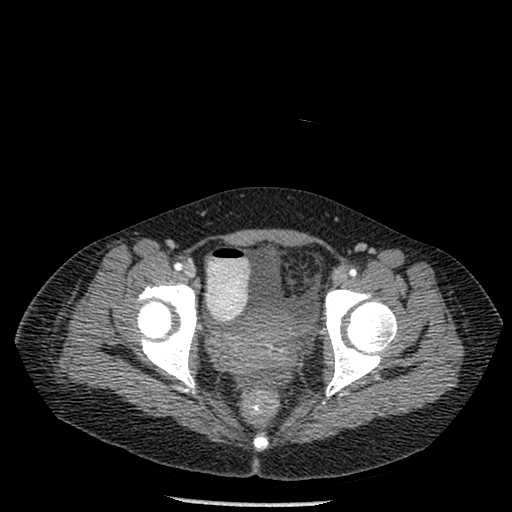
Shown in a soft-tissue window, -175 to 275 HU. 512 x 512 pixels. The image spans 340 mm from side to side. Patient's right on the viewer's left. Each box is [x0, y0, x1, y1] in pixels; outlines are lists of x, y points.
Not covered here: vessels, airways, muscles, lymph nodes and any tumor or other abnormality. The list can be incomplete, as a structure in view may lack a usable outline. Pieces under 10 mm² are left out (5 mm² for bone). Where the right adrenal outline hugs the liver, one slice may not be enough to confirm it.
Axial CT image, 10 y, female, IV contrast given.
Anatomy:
- Head of the right femur: [139, 303, 170, 337]; area 4.0 cm²
- Small bowel: outline 223,245 236,245 248,249 253,255 255,264 252,296 247,314 241,322 229,327 213,323 206,315 203,306 206,256 213,248; area 16.1 cm²
- Uterus with cervix: [206, 336, 264, 372]; area 7.8 cm²
- Large bowel: [234, 353, 293, 387]; outline 274,265 277,267 280,273 283,290 287,296 295,296 304,292 310,287 313,289 312,295 298,308 293,309 288,307 274,293 270,280 270,275; area 9.1 cm²
- Rectum: [240, 386, 279, 429]; area 6.1 cm²
- Bladder: [249, 303, 291, 338]; area 5.3 cm²
- Head of the left femur: [347, 302, 396, 353]; area 8.6 cm²
- Remaining bones: outline 178,284 189,287 194,294 196,325 191,339 187,364 189,374 193,380 193,387 156,365 148,358 141,344 144,339 153,342 165,341 179,330 181,321 177,309 170,302 154,296 140,299 140,295 147,287; [254, 437, 267, 447]; outline 342,289 362,293 367,297 356,302 341,317 339,328 341,340 347,348 352,348 363,354 377,355 380,360 375,367 361,377 327,395 326,390 334,374 335,360 333,346 326,326 326,297 330,292
- Body surface (skin): outline 250,186 275,186 318,194 438,248 462,264 490,298 500,323 485,368 459,410 420,450 383,467 333,479 286,482 259,477 218,477 158,465 99,441 62,420 39,391 18,349 16,331 36,293 62,264 87,245 138,222 219,192